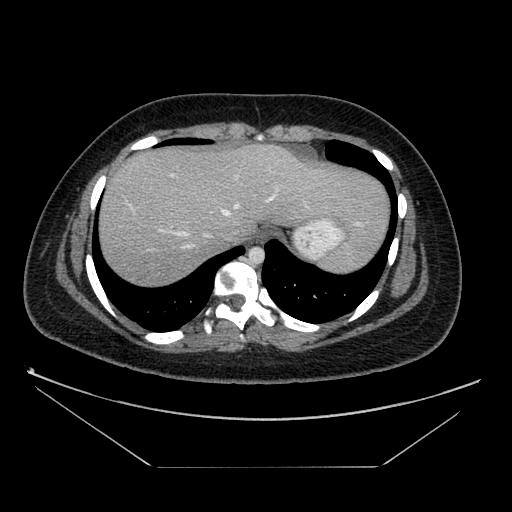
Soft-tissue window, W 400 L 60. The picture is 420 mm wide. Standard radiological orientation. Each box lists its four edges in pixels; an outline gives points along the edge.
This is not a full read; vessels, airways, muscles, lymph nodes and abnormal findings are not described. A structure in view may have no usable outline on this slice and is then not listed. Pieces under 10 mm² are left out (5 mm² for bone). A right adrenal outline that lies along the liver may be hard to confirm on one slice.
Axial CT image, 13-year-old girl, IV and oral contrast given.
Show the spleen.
Outline (346, 241) (349, 241) (354, 244) (361, 254) (360, 264) (355, 270) (347, 273) (334, 273) (323, 269) (317, 265) (319, 261) (328, 256) (342, 243).
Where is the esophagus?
Outline (263, 225) (270, 225) (274, 229) (274, 232) (271, 236) (263, 240) (259, 240) (256, 237) (256, 233) (258, 229).
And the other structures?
Spinal canal: outline (234, 294) (240, 294) (244, 296) (245, 300) (243, 304) (239, 307) (233, 306) (230, 302) (230, 297)
Right lung: outline (94, 238) (99, 245) (101, 257) (111, 271) (123, 281) (139, 288) (163, 288) (175, 284) (219, 254) (238, 246) (243, 252) (218, 267) (213, 276) (209, 297) (188, 321) (176, 329) (154, 331) (124, 314) (107, 295) (94, 264); left=171, top=138, right=198, bottom=143
Left lung: outline (331, 140) (366, 150) (387, 171) (397, 198) (397, 219) (385, 264) (373, 288) (350, 311) (328, 321) (312, 323) (281, 309) (263, 283) (266, 243) (276, 240) (298, 260) (328, 274) (346, 276) (364, 268) (380, 251) (392, 215) (390, 195) (377, 177) (326, 156) (326, 145)
Liver: outline (256, 143) (278, 145) (302, 162) (336, 165) (362, 172) (378, 181) (386, 191) (389, 214) (385, 233) (372, 257) (364, 258) (363, 249) (349, 237) (337, 218) (316, 213) (292, 226) (259, 222) (247, 240) (209, 257) (171, 283) (142, 286) (115, 272) (100, 245) (99, 211) (108, 182) (128, 158) (160, 148) (211, 153)
Stomach: outline (318, 215) (324, 215) (337, 221) (345, 230) (347, 236) (342, 243) (327, 255) (316, 261) (310, 261) (295, 250) (291, 243) (291, 234) (292, 231) (304, 220)
Bones: outline (88, 256) (90, 256) (91, 258) (97, 279) (105, 294) (107, 302) (113, 312) (112, 314) (100, 301) (90, 283) (86, 269) (86, 259); outline (102, 176) (105, 178) (105, 183) (95, 206) (92, 208) (90, 206) (91, 194) (97, 181); outline (151, 136) (153, 136) (156, 139) (157, 141) (155, 143) (146, 148) (132, 149) (132, 146) (136, 142); outline (173, 331) (181, 332) (182, 336) (179, 339) (168, 344) (154, 343) (146, 338) (146, 336) (150, 333) (166, 333); left=205, top=324, right=211, bottom=333; outline (232, 262) (244, 263) (255, 272) (257, 291) (259, 293) (262, 289) (265, 289) (274, 305) (264, 304) (258, 298) (255, 301) (269, 311) (269, 315) (273, 320) (272, 325) (262, 323) (252, 314) (240, 329) (232, 321) (216, 315) (216, 309) (220, 304) (227, 306) (233, 312) (240, 312) (242, 310) (241, 307) (245, 303) (245, 296) (243, 294) (233, 292) (223, 295) (215, 292) (215, 280) (217, 275) (219, 275) (220, 282) (227, 290) (233, 290) (236, 280) (223, 268); outline (282, 313) (302, 322) (313, 324) (317, 326) (317, 328) (310, 332) (303, 332) (289, 328) (285, 324) (285, 320) (281, 315); outline (374, 291) (377, 292) (377, 297) (371, 306) (358, 317) (350, 320) (358, 306); outline (374, 150) (381, 152) (389, 159) (392, 165) (391, 169) (384, 166) (378, 160) (373, 152); outline (395, 238) (398, 241) (397, 251) (393, 262) (390, 264) (388, 255) (392, 242); outline (400, 194) (405, 198) (406, 201) (406, 211) (402, 217) (400, 217) (398, 212) (398, 196)
Skin surface: outline (208, 92) (314, 94) (346, 100) (389, 122) (416, 148) (441, 189) (461, 260) (461, 295) (457, 313) (449, 332) (433, 351) (403, 367) (352, 379) (270, 387) (209, 385) (137, 373) (99, 361) (53, 341) (33, 325) (23, 295) (26, 259) (40, 215) (71, 164) (100, 133) (128, 112) (161, 98)